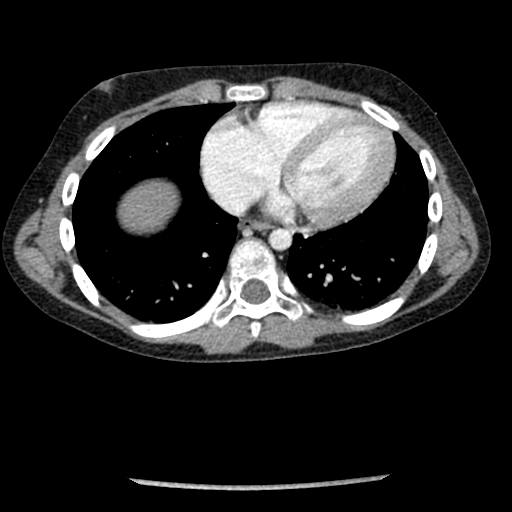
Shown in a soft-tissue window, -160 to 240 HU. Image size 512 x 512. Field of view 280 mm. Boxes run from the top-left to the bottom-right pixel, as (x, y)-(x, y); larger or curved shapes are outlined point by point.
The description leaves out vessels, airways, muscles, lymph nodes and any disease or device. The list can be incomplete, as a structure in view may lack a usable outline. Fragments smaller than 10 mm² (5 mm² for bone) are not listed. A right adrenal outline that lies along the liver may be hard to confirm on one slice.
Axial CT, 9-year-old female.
On this slice:
- Vertebral canal: outline (251, 279) (260, 280) (265, 284) (267, 288) (267, 294) (264, 300) (259, 303) (249, 303) (245, 300) (243, 296) (242, 288) (244, 284)
- Right lung: outline (206, 104) (227, 104) (229, 108) (215, 119) (201, 140) (197, 175) (207, 199) (236, 219) (235, 236) (216, 285) (198, 307) (179, 318) (164, 314) (140, 316) (126, 306) (134, 292) (133, 287) (121, 303) (116, 303) (86, 272) (76, 246) (74, 201) (92, 163) (121, 132) (165, 110) with a hole (152, 171) (173, 175) (181, 183) (189, 206) (158, 241) (133, 243) (115, 228) (111, 205) (120, 190) with a hole (168, 268) (180, 276) (182, 289) (179, 292) (169, 281) (174, 274) (164, 271)
- Left lung: outline (397, 137) (417, 155) (427, 185) (425, 235) (415, 262) (391, 288) (384, 289) (382, 277) (377, 275) (371, 296) (362, 292) (357, 294) (361, 301) (359, 304) (348, 306) (335, 297) (325, 296) (323, 292) (308, 294) (303, 289) (306, 284) (298, 285) (288, 272) (290, 249) (296, 237) (307, 240) (362, 216) (398, 174) with a hole (326, 271) (334, 275) (334, 283) (324, 288) (321, 280) with a hole (351, 271) (365, 279) (363, 291) (351, 281)
- Heart: outline (288, 99) (352, 108) (378, 121) (393, 138) (393, 166) (384, 187) (361, 211) (332, 227) (304, 231) (233, 214) (213, 198) (202, 178) (202, 145) (209, 130) (221, 117) (247, 104)
- Esophagus: (238, 219)-(270, 229)
- Right nipple area: (97, 80)-(112, 91)
- Liver: outline (151, 179) (165, 180) (174, 185) (179, 192) (179, 203) (173, 215) (160, 229) (145, 234) (132, 233) (124, 229) (118, 220) (118, 203) (131, 188)
- Bone: outline (63, 218) (65, 218) (71, 223) (73, 230) (74, 243) (68, 250) (66, 250) (63, 247) (59, 236) (59, 227); outline (72, 173) (76, 174) (78, 177) (77, 189) (72, 202) (66, 205) (62, 200) (62, 191) (66, 179); outline (75, 264) (83, 270) (95, 288) (98, 297) (97, 305) (91, 302) (86, 297) (78, 285) (73, 273) (73, 266); outline (111, 127) (113, 128) (113, 133) (110, 139) (93, 158) (87, 159) (86, 152) (90, 144) (103, 131); outline (245, 242) (257, 243) (271, 256) (277, 276) (277, 287) (283, 295) (300, 306) (299, 316) (292, 319) (280, 311) (267, 313) (259, 318) (236, 314) (219, 326) (213, 321) (213, 312) (207, 321) (197, 327) (170, 336) (148, 337) (132, 329) (132, 326) (144, 324) (168, 324) (193, 315) (212, 298) (221, 281) (225, 294) (216, 306) (224, 304) (232, 292) (229, 281) (232, 258) with a hole (250, 277) (262, 279) (267, 284) (270, 296) (263, 303) (250, 304) (239, 296) (242, 284); outline (247, 85) (261, 86) (264, 91) (263, 95) (256, 99) (243, 100) (237, 100) (229, 96) (228, 91) (231, 88) (235, 86); (251, 323)-(259, 336); (283, 277)-(295, 294); outline (398, 298) (402, 300) (398, 308) (393, 313) (382, 320) (361, 325) (351, 324) (344, 320) (344, 318) (347, 316) (371, 310); outline (363, 102) (369, 102) (374, 104) (387, 112) (397, 123) (397, 129) (390, 128) (371, 116) (362, 106); outline (431, 235) (434, 235) (436, 237) (436, 249) (427, 269) (422, 272) (419, 267) (419, 259) (426, 240); (420, 150)-(436, 179); outline (435, 193) (439, 195) (442, 204) (441, 215) (437, 221) (432, 220) (428, 215) (428, 203) (432, 195)
- Body surface (skin): outline (306, 62) (345, 62) (385, 70) (411, 87) (441, 123) (473, 181) (490, 236) (490, 254) (485, 271) (473, 291) (458, 306) (403, 333) (362, 347) (283, 359) (198, 363) (157, 359) (104, 343) (50, 317) (16, 285) (1, 262) (1, 227) (64, 117) (90, 89) (114, 76) (158, 68)